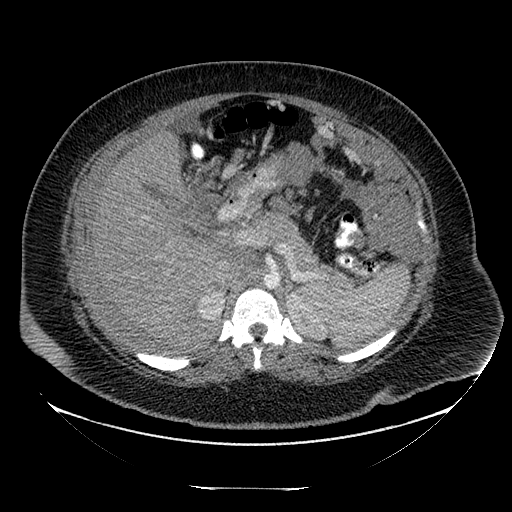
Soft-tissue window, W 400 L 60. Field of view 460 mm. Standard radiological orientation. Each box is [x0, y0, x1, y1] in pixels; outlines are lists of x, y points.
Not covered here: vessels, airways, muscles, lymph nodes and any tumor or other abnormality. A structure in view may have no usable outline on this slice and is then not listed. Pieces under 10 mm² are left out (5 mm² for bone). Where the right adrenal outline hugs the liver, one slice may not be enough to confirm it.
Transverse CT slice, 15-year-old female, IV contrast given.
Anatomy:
- Liver: outline 165,133 171,136 178,148 179,180 185,199 147,181 140,185 167,206 189,217 204,238 251,252 260,267 255,283 214,288 196,299 193,307 196,315 204,322 219,323 219,329 213,341 195,353 180,352 161,343 126,317 103,287 92,256 93,211 106,177 136,147; 159.2 cm²
- Large intestine: [186, 138, 206, 163]; outline 249,101 261,101 281,110 289,107 294,108 298,113 298,120 292,126 270,125 260,130 246,130 239,135 227,135 216,144 209,143 206,137 208,125 221,116 229,106; outline 345,210 349,210 355,215 362,232 362,242 357,250 357,254 366,259 384,260 387,262 379,271 361,281 334,259 334,234 340,216; 36.3 cm²
- Right kidney: [197, 291, 225, 321]; 5.4 cm²
- Duodenum: outline 231,192 240,196 253,198 255,199 255,201 251,204 236,224 228,228 221,228 215,222 215,214 219,206 226,201; 7.2 cm²
- Stomach: outline 293,142 303,146 311,157 311,171 304,182 284,185 261,196 243,195 232,190 235,179 243,176 258,163 276,154; 20.3 cm²
- Spinal canal: [247, 323, 267, 337]
- Pancreas: outline 263,210 277,210 297,221 301,235 315,249 321,260 328,266 354,278 357,281 355,287 349,289 339,288 326,283 325,278 316,272 301,271 293,251 287,243 269,243 269,238 251,225 251,218; 20.9 cm²
- Left kidney: outline 288,294 293,294 297,296 320,319 326,327 327,333 322,340 309,339 297,330 288,312 285,299; 8.9 cm²
- Spleen: outline 395,262 403,264 411,274 408,292 400,308 382,328 358,346 347,351 337,349 332,343 325,321 297,293 296,288 320,284 339,290 353,290; 42.3 cm²
- Bones: outline 140,353 161,356 171,359 183,358 188,360 188,363 184,367 181,367 179,369 165,370 149,365 141,360 138,356 138,354; outline 253,289 262,290 271,295 276,301 282,318 287,318 290,321 294,331 301,338 301,342 293,341 285,335 281,345 265,342 263,337 268,327 258,321 248,328 248,332 253,338 251,342 245,342 237,347 233,343 231,335 224,340 219,338 224,322 232,319 237,299 244,292; [253, 347, 261, 368]; outline 393,330 394,334 390,340 378,351 366,357 350,362 343,361 338,358 339,356 343,356 363,348; [418, 221, 424, 229]
- Skin surface: outline 223,60 300,62 346,72 395,96 430,129 466,188 474,218 477,253 502,308 502,324 494,349 475,378 447,383 403,401 381,405 359,417 329,425 279,430 207,429 153,419 114,405 71,382 25,343 19,327 23,222 38,175 60,137 86,108 124,84 177,66